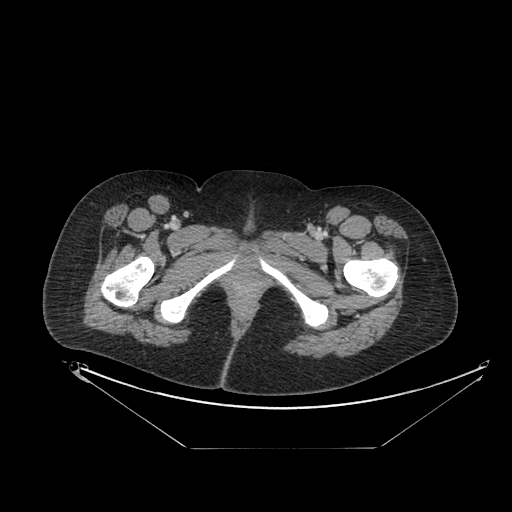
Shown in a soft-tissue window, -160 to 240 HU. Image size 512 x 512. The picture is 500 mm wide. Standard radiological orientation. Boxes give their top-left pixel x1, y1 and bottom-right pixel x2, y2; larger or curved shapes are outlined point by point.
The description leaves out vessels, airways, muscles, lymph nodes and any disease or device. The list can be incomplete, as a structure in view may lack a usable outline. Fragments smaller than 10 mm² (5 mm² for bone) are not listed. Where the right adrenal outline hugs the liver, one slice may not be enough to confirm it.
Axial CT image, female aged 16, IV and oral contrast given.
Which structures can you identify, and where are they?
Right proximal femur: x1=101 y1=257 x2=153 y2=306. The left proximal femur is at x1=344 y1=259 x2=397 y2=296. The other bones are at outline [232, 261, 233, 263, 227, 271, 207, 283, 195, 294, 187, 305, 183, 317, 179, 321, 172, 322, 163, 317, 160, 310, 163, 301, 170, 300, 187, 292, 208, 274]; outline [261, 261, 265, 262, 269, 266, 282, 273, 299, 291, 308, 298, 325, 306, 328, 311, 328, 315, 325, 321, 316, 326, 307, 323, 302, 308, 295, 296, 278, 279, 266, 272, 262, 268]. The outer skin contour is at outline [133, 170, 175, 172, 196, 182, 229, 170, 260, 170, 290, 176, 314, 189, 368, 184, 391, 190, 423, 215, 437, 237, 457, 294, 455, 324, 441, 343, 379, 375, 343, 389, 303, 397, 243, 397, 220, 389, 192, 389, 93, 353, 65, 347, 51, 336, 42, 313, 42, 290, 52, 252, 79, 200, 104, 180].